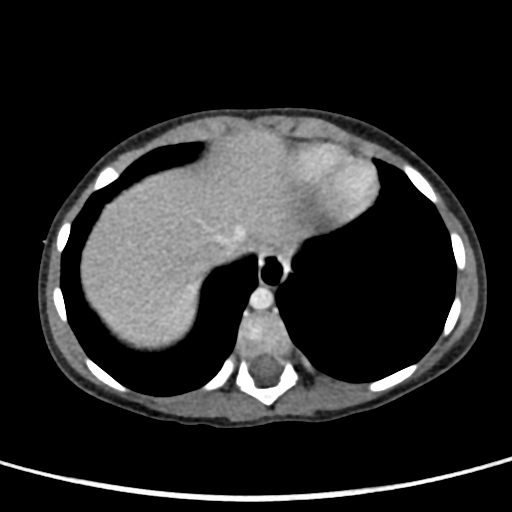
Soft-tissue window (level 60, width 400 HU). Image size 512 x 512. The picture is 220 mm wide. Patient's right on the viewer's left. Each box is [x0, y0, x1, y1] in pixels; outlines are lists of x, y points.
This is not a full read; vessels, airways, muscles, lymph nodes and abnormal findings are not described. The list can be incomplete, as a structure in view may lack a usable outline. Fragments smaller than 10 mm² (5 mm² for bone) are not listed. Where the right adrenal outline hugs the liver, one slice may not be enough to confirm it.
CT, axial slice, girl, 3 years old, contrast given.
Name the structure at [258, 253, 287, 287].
Esophagus.
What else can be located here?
- Spinal canal: [251, 355, 279, 381]
- Right lung: outline 179,144 198,147 185,161 145,173 117,191 101,206 79,252 77,276 81,298 98,324 105,345 131,366 155,368 178,353 190,338 198,321 206,283 214,273 236,273 254,259 257,283 247,297 233,347 218,371 194,389 173,395 153,395 137,391 115,379 82,346 66,312 61,284 62,253 74,221 94,193 115,182 127,168 147,154
- Left lung: [262, 260, 281, 283]; outline 377,160 401,171 437,210 447,230 455,261 453,299 437,338 420,358 378,379 348,381 319,369 292,340 276,295 296,272 295,266 307,257 314,243 349,226 376,205 382,190
- Heart: outline 304,141 326,142 351,150 372,164 378,178 375,197 365,210 342,225 316,233 304,231 294,224 284,192 284,153 291,144
- Liver: outline 251,128 269,130 282,141 281,182 285,207 292,224 303,236 290,249 251,248 209,266 197,288 192,321 185,332 173,341 140,346 125,340 101,317 84,286 82,258 95,226 108,207 130,189 159,174 201,161 223,136
- Bones: [53, 288, 65, 320]; [57, 223, 69, 250]; outline 87,360 91,361 104,371 124,389 121,390 115,388 99,379 89,368; [95, 168, 117, 188]; [206, 360, 232, 389]; outline 243,362 246,365 247,371 253,381 254,386 258,389 275,387 280,382 281,376 287,364 289,364 292,367 297,378 293,385 280,394 271,403 266,404 244,391 237,383 240,366; [371, 366, 415, 390]; outline 407,166 415,170 428,183 436,197 435,201 423,193 414,184 406,172 405,168; [445, 299, 460, 333]; [452, 234, 465, 268]
- Skin surface: outline 218,108 313,108 350,116 401,142 442,179 473,227 487,283 481,328 472,346 458,362 426,383 366,411 315,423 279,422 237,429 186,425 143,415 91,395 65,375 46,342 39,307 42,258 58,213 91,168 127,138 171,118